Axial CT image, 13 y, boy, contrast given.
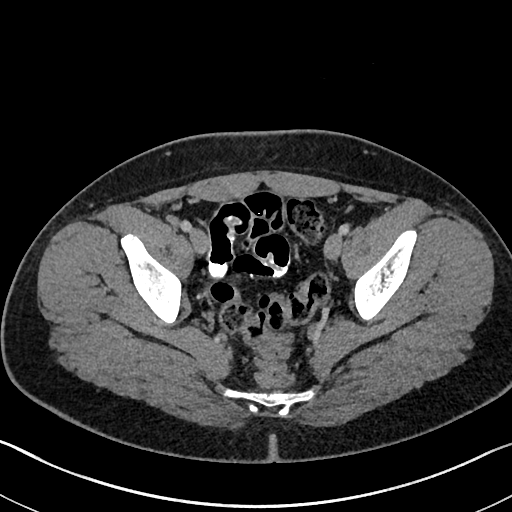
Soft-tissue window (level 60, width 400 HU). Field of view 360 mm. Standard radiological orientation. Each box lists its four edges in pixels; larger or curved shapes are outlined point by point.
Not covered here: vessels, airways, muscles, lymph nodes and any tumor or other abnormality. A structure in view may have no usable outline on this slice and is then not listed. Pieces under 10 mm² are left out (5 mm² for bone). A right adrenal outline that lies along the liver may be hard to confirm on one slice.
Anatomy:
Small intestine: outline (255, 191) (274, 192) (283, 199) (285, 226) (281, 232) (291, 248) (287, 271) (276, 279) (250, 281) (245, 275) (228, 267) (223, 277) (210, 279) (206, 256) (210, 248) (208, 223) (212, 215) (221, 204) (239, 200) with a hole (247, 230) (249, 234) (242, 241) (242, 250) (235, 254) (233, 240)
Large intestine: outline (228, 269) (241, 276) (245, 297) (254, 306) (259, 297) (271, 288) (280, 287) (289, 293) (315, 271) (322, 271) (327, 276) (331, 298) (318, 309) (308, 325) (276, 332) (253, 349) (221, 327) (219, 317) (222, 309) (212, 300) (208, 291) (210, 283) (221, 280); outline (290, 198) (311, 199) (332, 217) (333, 228) (322, 243) (318, 245) (310, 245) (304, 242) (287, 223) (284, 214) (284, 204)
Rectum: outline (281, 332) (292, 332) (295, 335) (293, 353) (288, 360) (288, 366) (295, 374) (295, 380) (293, 384) (285, 390) (269, 391) (262, 389) (256, 383) (254, 354) (261, 344)
Bones: outline (128, 234) (137, 237) (146, 251) (159, 264) (171, 272) (181, 285) (177, 315) (169, 323) (153, 311) (134, 284) (129, 261) (122, 246) (122, 239); outline (228, 390) (246, 394) (266, 395) (302, 394) (310, 391) (312, 395) (308, 399) (302, 399) (293, 402) (288, 407) (287, 412) (282, 415) (280, 413) (280, 411) (284, 407) (282, 403) (268, 405) (247, 397) (234, 397) (226, 394); left=250, top=406, right=255, bottom=411; outline (409, 230) (415, 233) (415, 242) (403, 280) (374, 316) (369, 319) (363, 318) (356, 307) (354, 298) (357, 281) (386, 254) (401, 234)
Skin surface: outline (296, 128) (357, 136) (422, 165) (465, 196) (510, 247) (510, 391) (433, 431) (362, 453) (295, 463) (217, 463) (163, 455) (106, 439) (58, 417) (29, 399) (13, 384) (1, 366) (1, 307) (26, 251) (46, 223) (70, 199) (118, 164) (172, 140) (210, 132)